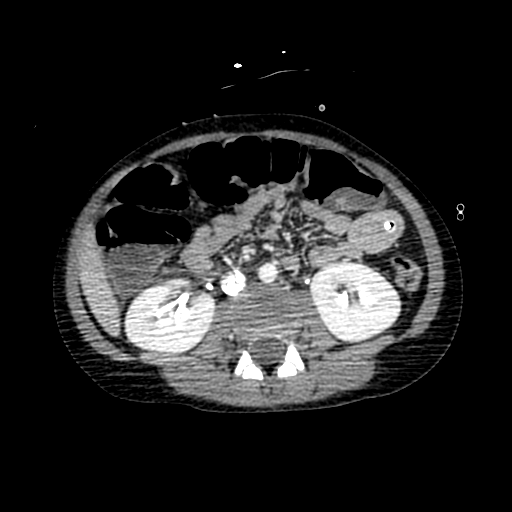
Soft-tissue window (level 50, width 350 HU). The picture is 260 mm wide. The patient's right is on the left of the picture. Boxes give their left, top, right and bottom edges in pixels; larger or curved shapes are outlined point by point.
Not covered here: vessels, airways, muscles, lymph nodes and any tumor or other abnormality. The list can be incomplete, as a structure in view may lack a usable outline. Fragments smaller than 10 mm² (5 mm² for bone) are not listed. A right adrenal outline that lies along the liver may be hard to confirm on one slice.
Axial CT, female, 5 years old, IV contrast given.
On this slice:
Liver at outline (86, 227) (88, 229) (91, 246) (115, 301) (119, 324) (116, 336) (110, 334) (99, 322) (84, 290) (79, 269) (78, 252); area 5.4 cm². Large bowel at outline (252, 132) (289, 136) (354, 157) (384, 182) (388, 193) (385, 204) (362, 211) (337, 211) (285, 189) (261, 185) (239, 207) (206, 217) (181, 250) (165, 259) (147, 282) (120, 299) (93, 239) (94, 221) (116, 178) (137, 164) (182, 148); left=390, top=255, right=421, bottom=291; area 59.0 cm². Right kidney at outline (182, 278) (189, 281) (189, 286) (164, 300) (159, 311) (167, 318) (182, 318) (189, 311) (197, 293) (206, 292) (212, 297) (214, 308) (210, 325) (203, 337) (196, 345) (183, 351) (150, 350) (134, 344) (128, 338) (124, 326) (130, 304) (143, 291); area 11.2 cm². Small bowel: outline (261, 189) (285, 192) (331, 214) (350, 217) (392, 208) (402, 215) (403, 230) (392, 243) (377, 251) (310, 265) (310, 248) (324, 244) (329, 237) (324, 231) (294, 216) (285, 220) (280, 235) (275, 239) (263, 241) (252, 231) (245, 233) (224, 250) (214, 270) (196, 272) (183, 264) (180, 257) (200, 226) (219, 216) (240, 211); left=277, top=252, right=299, bottom=271; area 22.5 cm². The left kidney is at outline (333, 261) (367, 266) (392, 286) (400, 301) (399, 314) (393, 324) (371, 337) (352, 343) (340, 339) (328, 329) (316, 307) (310, 283) (322, 266); area 14.1 cm². Bone: outline (245, 351) (250, 356) (252, 363) (262, 373) (261, 379) (244, 378) (241, 374) (236, 374) (236, 368) (240, 358); outline (290, 346) (295, 348) (303, 364) (303, 369) (299, 370) (297, 368) (295, 375) (280, 377) (277, 372) (278, 368) (284, 363) (285, 355). Body surface (skin) at outline (264, 112) (311, 116) (340, 128) (398, 168) (435, 207) (453, 239) (463, 282) (461, 314) (447, 350) (432, 369) (398, 391) (323, 409) (216, 413) (183, 405) (130, 401) (105, 391) (82, 370) (68, 351) (54, 313) (54, 261) (68, 219) (102, 176) (155, 136) (210, 116).